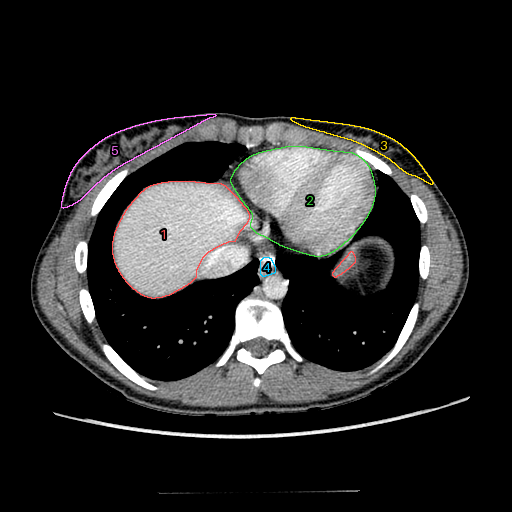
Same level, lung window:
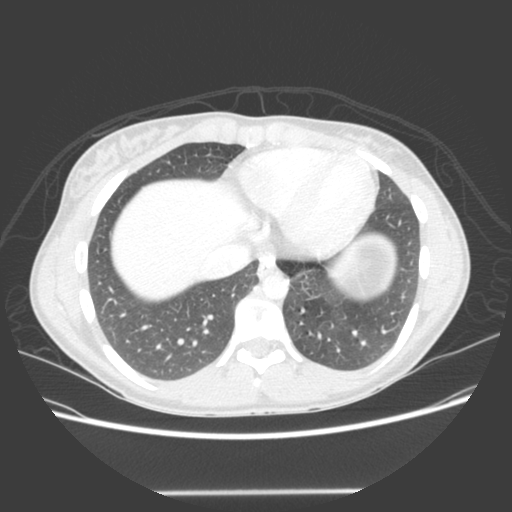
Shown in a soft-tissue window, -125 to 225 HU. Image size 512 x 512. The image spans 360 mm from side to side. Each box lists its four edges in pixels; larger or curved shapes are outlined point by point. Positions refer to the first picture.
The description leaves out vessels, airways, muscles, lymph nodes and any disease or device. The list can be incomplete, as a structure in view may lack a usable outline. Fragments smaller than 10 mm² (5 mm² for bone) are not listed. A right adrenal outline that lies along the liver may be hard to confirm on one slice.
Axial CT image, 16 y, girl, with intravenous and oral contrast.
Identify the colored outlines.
1: liver
2: heart
3: left breast
4: esophagus
5: right breast
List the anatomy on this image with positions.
- Right breast: outline (206, 114) (216, 115) (124, 163) (105, 176) (80, 200) (67, 207) (61, 207) (64, 188) (73, 167) (90, 148) (105, 137) (155, 120)
- Right lung: outline (204, 142) (236, 144) (242, 149) (213, 179) (171, 178) (142, 186) (125, 204) (113, 224) (110, 232) (111, 263) (125, 286) (145, 302) (167, 300) (196, 284) (226, 278) (245, 268) (253, 270) (256, 280) (234, 305) (231, 334) (215, 358) (180, 377) (153, 377) (132, 366) (108, 339) (92, 297) (88, 249) (102, 209) (129, 176) (179, 146)
- Liver: outline (168, 181) (221, 183) (247, 209) (249, 219) (235, 241) (214, 248) (202, 258) (196, 277) (190, 283) (169, 295) (151, 298) (137, 292) (122, 277) (114, 262) (112, 241) (122, 215) (138, 194) (150, 185); outline (350, 251) (352, 251) (355, 256) (355, 262) (344, 272) (334, 277) (332, 275) (332, 272)
- Heart: outline (285, 146) (352, 152) (361, 157) (371, 170) (375, 196) (367, 217) (347, 241) (326, 255) (302, 253) (256, 233) (250, 227) (251, 212) (230, 182) (234, 170) (249, 156)
- Vertebral canal: left=248, top=337, right=270, bottom=355
- Esophagus: left=260, top=257, right=275, bottom=276
- Left lung: outline (381, 174) (391, 179) (408, 199) (417, 219) (419, 250) (415, 293) (397, 336) (386, 351) (357, 369) (336, 369) (309, 359) (294, 345) (282, 309) (290, 279) (279, 264) (284, 260) (326, 262) (327, 275) (333, 284) (356, 300) (368, 300) (384, 292) (396, 272) (396, 249) (387, 237) (365, 228) (375, 208)
- Left breast: outline (291, 117) (360, 126) (384, 134) (406, 148) (419, 162) (433, 183) (430, 184) (414, 175) (406, 173) (388, 158) (360, 143) (305, 127) (292, 121) (290, 119)
- Bone: left=75, top=242, right=87, bottom=271; left=79, top=290, right=94, bottom=321; outline (124, 170) (126, 173) (122, 180) (111, 193) (101, 208) (96, 213) (93, 214) (91, 212) (92, 206) (97, 195) (114, 176); outline (104, 346) (109, 346) (140, 378) (155, 388) (149, 389) (141, 386) (125, 376) (108, 359) (104, 351); outline (247, 300) (261, 301) (263, 303) (267, 302) (280, 311) (284, 333) (287, 335) (290, 347) (301, 358) (300, 361) (298, 361) (288, 351) (285, 344) (278, 338) (268, 339) (259, 335) (244, 341) (239, 341) (234, 346) (224, 364) (218, 365) (218, 362) (230, 347) (232, 338) (236, 331) (236, 310) (243, 301) with a hole (256, 304) (265, 305) (271, 311) (267, 312) (257, 325) (251, 314) (246, 311) (250, 305); outline (241, 349) (248, 351) (250, 355) (256, 359) (266, 358) (272, 352) (278, 349) (283, 352) (285, 357) (280, 362) (269, 365) (260, 374) (254, 367) (241, 362) (237, 358) (237, 353); left=254, top=379, right=259, bottom=386; outline (358, 150) (368, 153) (381, 160) (390, 169) (390, 173) (385, 173) (376, 168) (371, 163) (360, 156) (357, 153); outline (415, 305) (417, 305) (418, 310) (410, 334) (397, 353) (388, 361) (381, 365) (382, 362) (396, 346) (398, 338) (406, 323) (408, 316); outline (413, 195) (417, 196) (423, 202) (426, 208) (427, 218) (423, 222) (417, 216) (412, 205) (411, 197); left=419, top=246, right=430, bottom=278
- Body surface (skin): outline (210, 112) (264, 119) (291, 116) (370, 128) (403, 145) (432, 178) (463, 233) (469, 262) (467, 284) (459, 305) (441, 333) (399, 378) (369, 395) (334, 407) (257, 415) (183, 415) (128, 400) (82, 367) (44, 328) (32, 304) (32, 271) (58, 213) (68, 178) (80, 158) (100, 140) (129, 126)